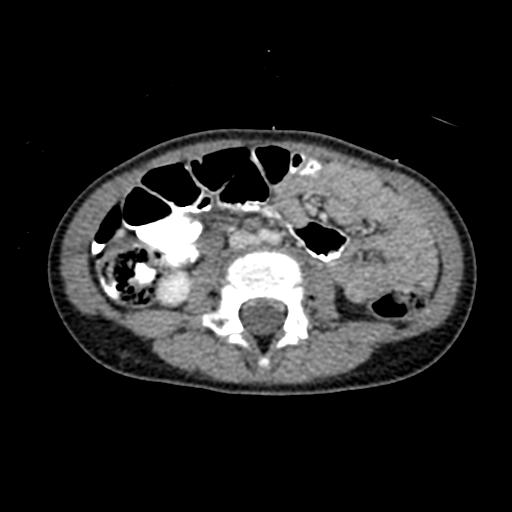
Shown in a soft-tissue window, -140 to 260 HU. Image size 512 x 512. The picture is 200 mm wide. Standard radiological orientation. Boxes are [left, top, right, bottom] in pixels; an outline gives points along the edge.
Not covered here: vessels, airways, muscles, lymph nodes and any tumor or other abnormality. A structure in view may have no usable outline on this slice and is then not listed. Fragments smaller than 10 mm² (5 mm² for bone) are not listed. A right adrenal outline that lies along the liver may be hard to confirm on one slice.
Pediatric CT, axial slice, male under 2 years old, with intravenous and oral contrast.
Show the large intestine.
Outline 118,199 121,200 121,218 125,228 160,251 168,266 153,301 140,308 124,307 111,300 96,277 92,253 93,235 106,210; outline 390,291 408,292 423,296 426,301 425,306 417,316 404,324 385,321 374,316 366,309 366,306 370,301.
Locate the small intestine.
Outline 258,143 290,146 372,169 408,197 437,245 439,263 433,293 426,295 394,288 363,303 352,303 325,267 298,243 292,233 267,216 240,213 238,224 224,231 224,243 219,249 190,267 173,270 161,249 125,225 122,196 146,170 226,146.
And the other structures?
Right kidney: outline 177,270 184,270 188,273 190,285 189,294 187,298 180,304 174,306 167,306 164,305 158,299 156,294 157,287 158,284 165,277
Bones: outline 265,251 284,254 298,265 301,280 294,286 302,289 300,305 307,320 307,336 299,338 296,343 278,347 278,342 286,334 283,327 288,316 288,307 279,299 262,296 242,302 237,311 243,328 240,335 246,345 231,342 228,334 218,334 204,325 202,318 219,310 222,289 230,283 227,278 230,266 247,254
Skin surface: outline 218,130 295,130 326,134 397,160 434,183 460,214 473,245 476,263 475,292 469,315 445,353 422,371 389,384 288,396 222,393 136,379 112,371 88,355 63,324 50,292 48,256 60,220 84,189 115,166 169,140